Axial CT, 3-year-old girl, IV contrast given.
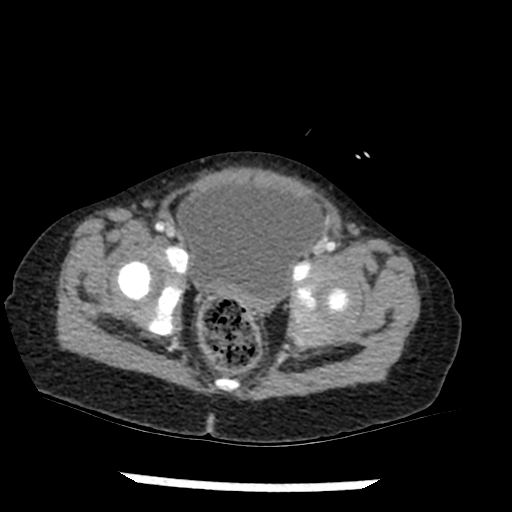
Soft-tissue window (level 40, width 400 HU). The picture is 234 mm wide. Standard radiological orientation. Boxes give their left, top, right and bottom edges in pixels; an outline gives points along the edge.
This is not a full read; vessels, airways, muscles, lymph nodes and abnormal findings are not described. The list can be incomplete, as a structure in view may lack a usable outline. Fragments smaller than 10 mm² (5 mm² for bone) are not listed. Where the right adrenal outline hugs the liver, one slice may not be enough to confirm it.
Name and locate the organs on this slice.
Urinary bladder at outline (230, 177) (275, 182) (310, 197) (323, 212) (324, 222) (319, 236) (293, 264) (287, 292) (278, 301) (261, 301) (225, 282) (198, 288) (192, 283) (190, 248) (176, 217) (177, 209) (194, 191). Rectum: outline (216, 293) (231, 294) (242, 300) (257, 327) (262, 354) (257, 365) (246, 373) (231, 376) (219, 373) (210, 366) (199, 348) (195, 334) (198, 310) (209, 296). The right femoral head is at outline (131, 261) (143, 262) (147, 266) (149, 271) (150, 281) (148, 292) (144, 297) (138, 300) (133, 300) (124, 294) (121, 291) (117, 282) (118, 273) (121, 267) (124, 264). Left femoral head: left=327, top=287, right=348, bottom=311. The other bones are at outline (168, 287) (180, 291) (177, 301) (170, 313) (171, 329) (168, 333) (165, 334) (156, 333) (150, 329) (150, 324) (158, 316) (158, 301) (163, 291); left=166, top=248, right=187, bottom=272; left=216, top=379, right=237, bottom=388; left=294, top=264, right=309, bottom=280; left=298, top=288, right=313, bottom=306. The skin surface is at outline (233, 151) (276, 154) (310, 167) (442, 271) (453, 292) (461, 332) (443, 385) (428, 406) (396, 421) (320, 441) (285, 446) (248, 446) (205, 438) (175, 437) (100, 413) (69, 407) (51, 398) (37, 385) (14, 337) (6, 301) (16, 270) (38, 237) (67, 214) (169, 168).